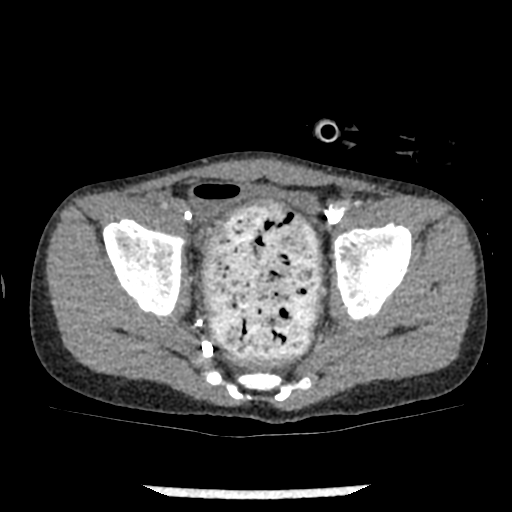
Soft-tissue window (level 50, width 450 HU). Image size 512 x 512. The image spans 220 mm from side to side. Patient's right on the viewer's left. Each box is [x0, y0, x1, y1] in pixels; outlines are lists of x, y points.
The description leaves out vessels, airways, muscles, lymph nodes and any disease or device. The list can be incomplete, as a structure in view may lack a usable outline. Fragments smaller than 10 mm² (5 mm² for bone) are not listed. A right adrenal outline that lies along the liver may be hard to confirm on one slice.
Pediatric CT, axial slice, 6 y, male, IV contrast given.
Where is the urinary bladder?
Outline 199,182 263,184 288,191 308,192 316,197 319,203 319,210 312,214 283,199 268,195 250,195 230,203 213,215 198,217 193,211 189,192 190,188.
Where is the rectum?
Outline 252,198 275,200 299,213 315,232 321,252 321,290 312,341 300,357 274,368 247,367 226,358 212,342 204,310 202,265 210,236 229,209.
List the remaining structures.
- Bones: outline 122,220 131,220 148,230 178,237 182,241 179,290 173,308 165,315 141,308 118,279 106,250 104,230 109,224; [206, 372, 221, 384]; [228, 385, 240, 398]; [240, 374, 279, 389]; [276, 386, 293, 400]; [296, 379, 310, 388]; outline 388,224 406,228 411,236 407,269 376,313 355,319 349,314 338,287 334,253 336,239 355,229 381,228
- Skin surface: outline 231,152 274,152 297,156 416,184 448,200 473,229 485,272 485,339 471,372 450,391 425,401 363,415 317,417 281,425 236,417 167,415 128,409 98,401 61,383 40,360 30,330 30,283 34,260 44,229 56,209 71,194 91,184